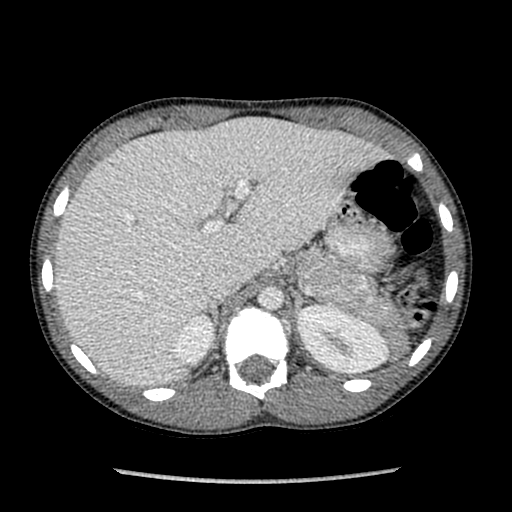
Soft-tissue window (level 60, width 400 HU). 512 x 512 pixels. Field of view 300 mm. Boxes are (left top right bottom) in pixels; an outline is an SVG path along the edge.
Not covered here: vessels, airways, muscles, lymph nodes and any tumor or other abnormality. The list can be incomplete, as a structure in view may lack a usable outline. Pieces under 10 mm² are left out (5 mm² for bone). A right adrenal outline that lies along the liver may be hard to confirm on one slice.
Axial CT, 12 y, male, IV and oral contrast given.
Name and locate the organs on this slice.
Liver: outline M248 116L277 118L311 128L342 130L387 153L370 160L353 174L312 237L238 288L210 298L185 321L173 340L170 357L176 365L191 371L188 378L157 387L122 381L80 347L60 310L55 255L68 203L99 160L136 138L166 130L191 131Z; 175.2 cm²
Right kidney: outline M204 314L209 317L215 330V336L211 347L203 360L197 366L191 367L179 363L173 358L172 355L174 343L178 334L192 318L197 315Z; 5.5 cm²
Right adrenal gland: (208 300 218 324)
Spinal canal: outline M253 355L263 356L271 362V373L267 378L263 380H252L242 375V363L246 358Z
Left adrenal gland: (289 287 310 309)
Pancreas: outline M314 247L339 267L365 279L400 313L409 338V349L403 357L392 355L388 339L380 328L345 309L317 299L300 287L296 260L301 252Z; 16.2 cm²
Left kidney: outline M310 305L334 308L377 330L386 342L387 357L371 369L349 374L335 372L320 364L303 345L296 326L299 311Z; 15.6 cm²
Stomach: outline M345 199L383 227L393 238V249L387 263L380 272L373 276L360 274L335 256L326 246L327 224Z; 11.9 cm²
Large intestine: outline M386 157L395 158L409 173L413 181L412 191L417 207L433 227V245L418 257H411L385 225L361 209L350 190V184L356 175Z; outline M407 285L417 286L419 294L422 297L433 298L436 301V312L423 326L418 329L412 328L407 323L404 313L396 299L397 291Z; 20.0 cm²
Bones: (42 261 53 289); (54 190 67 214); (72 346 95 372); outline M155 388H168L172 390L173 393L170 397L160 401L149 399L145 395V392L147 390Z; outline M246 308H255L276 318L286 340L287 350L283 357L285 381L277 387L268 389L260 398L237 389L230 383L226 336L233 318Z with a hole M254 353L279 363L270 379L260 386L246 384L234 367L236 363Z; (345 379 369 391); (409 154 421 170); (410 340 429 364); (439 205 451 230); (446 272 457 300)
Skin surface: outline M177 96L238 100L336 96L360 100L402 123L426 146L444 170L463 207L471 240L472 271L467 309L461 327L442 360L391 408L358 425L332 431L264 427L226 437H190L142 425L115 414L85 392L55 358L40 328L30 283V241L44 193L79 142L105 119L141 102Z